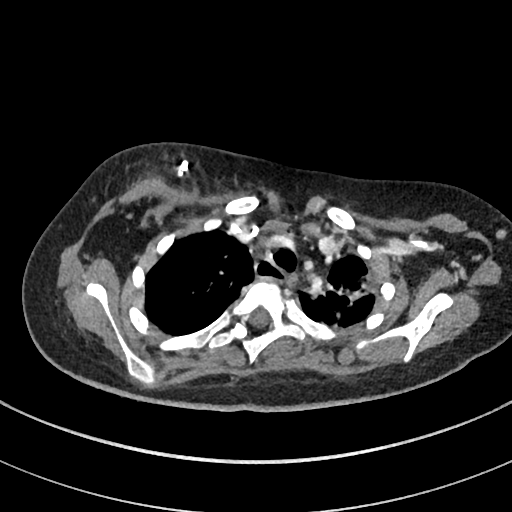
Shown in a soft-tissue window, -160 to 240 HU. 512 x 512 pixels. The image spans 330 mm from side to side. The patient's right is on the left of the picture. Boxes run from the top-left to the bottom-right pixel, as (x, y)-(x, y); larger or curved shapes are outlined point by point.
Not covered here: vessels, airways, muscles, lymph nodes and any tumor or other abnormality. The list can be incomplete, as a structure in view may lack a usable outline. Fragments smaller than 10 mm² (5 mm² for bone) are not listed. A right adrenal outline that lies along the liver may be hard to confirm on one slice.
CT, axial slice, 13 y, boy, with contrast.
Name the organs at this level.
Spinal canal, right lung, left lung and esophagus.
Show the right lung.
Outline (215, 230) (246, 248) (253, 278) (210, 323) (189, 333) (168, 333) (149, 317) (146, 310) (146, 277) (175, 242).
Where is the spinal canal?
Outline (258, 308) (266, 310) (269, 314) (269, 322) (264, 327) (260, 328) (253, 326) (249, 320) (250, 314).
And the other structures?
Left lung: outline (346, 255) (357, 256) (367, 268) (361, 287) (352, 296) (358, 298) (371, 294) (374, 298) (371, 310) (362, 320) (347, 326) (315, 321) (303, 311) (300, 295) (316, 297) (329, 291) (332, 288) (328, 281) (330, 268) (335, 261)
Esophagus: outline (262, 258) (269, 260) (277, 266) (285, 274) (286, 279) (281, 282) (258, 277) (255, 271) (255, 265)
Bones: outline (90, 283) (99, 284) (106, 291) (109, 314) (111, 316) (117, 332) (128, 349) (151, 369) (151, 381) (145, 381) (133, 375) (130, 372) (128, 368) (128, 359) (118, 339) (118, 335) (109, 316) (106, 313) (101, 302) (96, 297) (90, 295) (86, 290) (88, 284); outline (133, 307) (137, 308) (145, 316) (147, 320) (147, 327) (145, 333) (140, 332) (130, 319) (129, 312) (130, 309); (132, 266)-(144, 286); (156, 234)-(174, 253); outline (226, 312) (228, 316) (227, 323) (198, 347) (184, 347) (179, 349) (163, 349) (161, 347) (161, 344) (163, 342) (171, 338) (192, 334) (202, 330); (204, 220)-(220, 229); outline (237, 323) (241, 324) (246, 330) (246, 334) (242, 338) (234, 336) (227, 343) (210, 347) (209, 344) (213, 338) (217, 343) (220, 338) (220, 335) (229, 334); outline (243, 197) (254, 197) (258, 201) (258, 203) (251, 211) (247, 213) (236, 214) (228, 213) (226, 211) (226, 206) (231, 201); outline (261, 282) (273, 284) (279, 290) (279, 296) (283, 304) (280, 317) (281, 323) (284, 326) (297, 326) (303, 332) (304, 336) (303, 338) (300, 338) (294, 335) (281, 335) (260, 350) (253, 361) (250, 361) (250, 355) (244, 346) (244, 342) (273, 331) (275, 329) (274, 320) (270, 313) (261, 304) (258, 304) (248, 313) (235, 313) (234, 309) (243, 300) (249, 289); outline (291, 300) (293, 300) (296, 306) (309, 319) (318, 324) (324, 325) (334, 335) (327, 339) (317, 337) (308, 333) (301, 325) (293, 321) (288, 316) (288, 308) (286, 306) (286, 301); outline (331, 208) (338, 208) (348, 213) (354, 222) (354, 226) (350, 229) (346, 229) (334, 222) (327, 213) (328, 210); (357, 246)-(371, 258); (367, 313)-(383, 328); outline (441, 293) (447, 295) (452, 300) (452, 303) (449, 307) (436, 314) (430, 328) (420, 338) (408, 360) (404, 359) (410, 346) (410, 341) (406, 336) (394, 335) (373, 341) (386, 332) (404, 326) (414, 320) (424, 306) (434, 296); (381, 282)-(394, 300)
Skin surface: outline (152, 142) (200, 144) (299, 168) (359, 178) (438, 182) (481, 198) (511, 221) (510, 339) (459, 371) (425, 387) (375, 401) (308, 411) (220, 412) (163, 407) (111, 395) (72, 379) (44, 357) (28, 330) (22, 305) (26, 264) (51, 221) (104, 161) (132, 146)